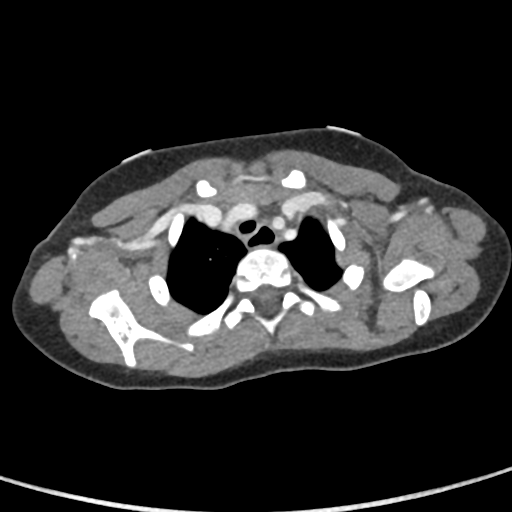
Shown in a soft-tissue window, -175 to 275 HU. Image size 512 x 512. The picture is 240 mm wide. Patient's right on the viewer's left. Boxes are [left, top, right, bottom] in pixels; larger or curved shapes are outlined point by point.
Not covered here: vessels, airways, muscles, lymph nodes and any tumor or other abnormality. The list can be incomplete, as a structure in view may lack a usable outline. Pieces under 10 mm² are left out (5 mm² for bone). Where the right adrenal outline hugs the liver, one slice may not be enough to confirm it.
CT, axial slice, 2 y, boy, contrast given.
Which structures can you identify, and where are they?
The vertebral canal is at [253, 284, 281, 315]. Right lung: outline 190,219 213,231 235,237 245,249 237,262 224,299 207,313 199,313 177,301 167,282 170,256; area 10.9 cm². Left lung: outline 308,219 316,222 329,239 333,248 333,262 341,272 337,279 324,289 314,288 281,249 284,243 293,242 298,237 302,224; area 5.3 cm². Esophagus at [245, 223, 278, 248]; area 1.3 cm². Bone at outline 112,290 118,292 139,325 169,341 152,338 137,339 132,347 135,359 135,364 132,366 126,363 122,350 111,336 105,324 100,319 92,317 89,314 92,302 102,294; [149, 275, 169, 305]; [168, 212, 183, 245]; outline 229,297 231,298 231,301 222,314 219,326 216,329 208,334 203,335 190,335 188,333 189,328 194,323 216,310; [197, 180, 216, 197]; [225, 299, 254, 328]; [237, 249, 290, 291]; outline 282,313 283,314 280,319 273,326 272,331 268,330 259,319 270,322; [281, 170, 305, 188]; [282, 292, 300, 309]; [301, 302, 313, 315]; [302, 288, 339, 311]; [328, 220, 345, 250]; [343, 265, 363, 289]; [383, 259, 433, 291]; [413, 290, 430, 324]. Body surface (skin) at outline 300,128 326,128 364,136 390,150 419,172 464,192 510,232 510,283 487,316 470,333 432,351 359,369 289,371 217,389 110,387 65,369 24,336 14,318 12,304 26,263 40,241 99,176 113,166 170,146.